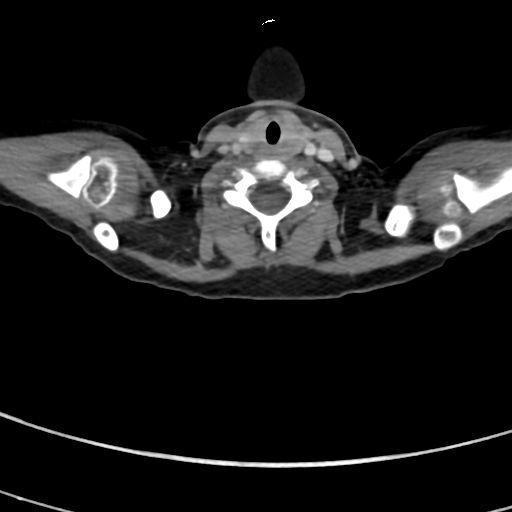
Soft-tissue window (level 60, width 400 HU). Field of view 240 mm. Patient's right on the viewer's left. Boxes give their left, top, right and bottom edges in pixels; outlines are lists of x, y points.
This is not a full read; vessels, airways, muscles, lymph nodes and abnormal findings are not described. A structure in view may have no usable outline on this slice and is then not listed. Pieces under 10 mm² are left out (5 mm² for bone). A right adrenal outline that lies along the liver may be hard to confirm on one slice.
Axial CT image, 4-year-old girl, with contrast.
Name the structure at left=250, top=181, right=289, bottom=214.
Vertebral canal.
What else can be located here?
- Bone: left=50, top=156, right=117, bottom=205; left=94, top=223, right=117, bottom=249; left=151, top=190, right=170, bottom=217; outline (241, 170) (248, 172) (255, 178) (255, 182) (248, 186) (245, 196) (257, 211) (268, 216) (280, 212) (291, 199) (292, 192) (290, 186) (284, 182) (284, 179) (289, 172) (292, 172) (294, 178) (300, 183) (317, 182) (311, 189) (311, 199) (306, 204) (294, 208) (277, 222) (274, 230) (274, 249) (269, 248) (262, 239) (262, 225) (260, 220) (247, 210) (229, 203) (224, 196) (226, 191) (236, 189) (234, 185) (243, 177) (240, 172); left=256, top=160, right=283, bottom=175; left=386, top=205, right=411, bottom=235; left=435, top=224, right=462, bottom=248; left=440, top=184, right=461, bottom=217; outline (510, 169) (510, 192) (491, 200) (473, 212) (470, 211) (468, 207) (459, 198) (454, 180) (455, 174) (473, 182) (479, 189) (485, 189) (496, 183) (503, 173)
- Body surface (skin): outline (272, 50) (285, 52) (294, 60) (309, 103) (337, 123) (364, 154) (375, 160) (392, 159) (422, 138) (447, 128) (510, 124) (510, 232) (458, 255) (421, 277) (374, 291) (317, 300) (211, 299) (122, 277) (37, 218) (1, 206) (1, 114) (98, 119) (125, 126) (159, 142) (183, 140) (244, 97) (256, 63)